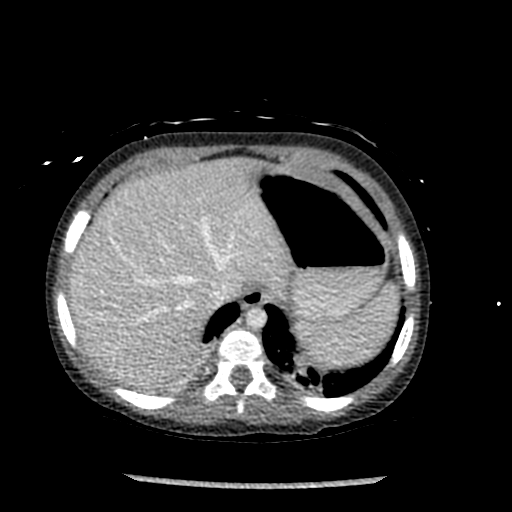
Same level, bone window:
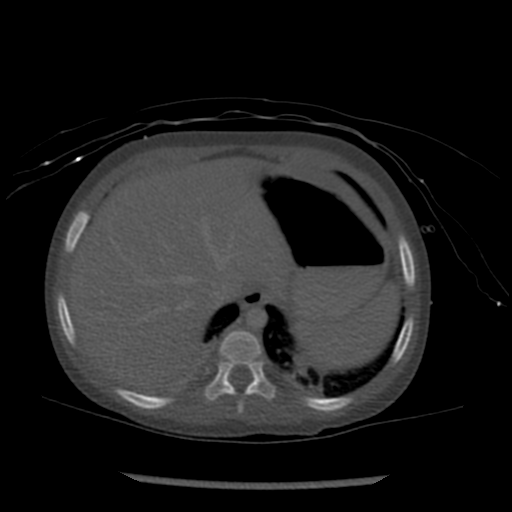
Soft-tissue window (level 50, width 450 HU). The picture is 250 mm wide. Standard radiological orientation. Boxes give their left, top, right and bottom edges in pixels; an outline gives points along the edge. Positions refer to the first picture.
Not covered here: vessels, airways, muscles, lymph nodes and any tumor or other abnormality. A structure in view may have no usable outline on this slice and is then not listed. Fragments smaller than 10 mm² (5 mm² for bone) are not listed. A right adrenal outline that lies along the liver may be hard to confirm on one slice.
CT, axial slice, boy under 2 years old, IV and oral contrast given.
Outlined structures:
- Liver: outline (238, 156) (277, 166) (257, 170) (252, 176) (251, 186) (289, 263) (285, 295) (272, 293) (256, 284) (241, 288) (206, 317) (191, 361) (165, 385) (138, 387) (107, 377) (84, 353) (68, 304) (69, 275) (82, 238) (102, 205) (125, 185) (163, 170)
- Right lung: outline (228, 304) (235, 304) (237, 306) (239, 310) (238, 315) (217, 334) (209, 338) (206, 337) (207, 328) (213, 316) (218, 310)
- Vertebral canal: left=228, top=364, right=252, bottom=389
- Esophagus: left=240, top=288, right=264, bottom=308
- Stomach: outline (261, 170) (288, 172) (340, 191) (382, 238) (390, 255) (387, 275) (379, 289) (357, 309) (326, 322) (303, 319) (293, 314) (289, 299) (290, 261) (254, 191) (254, 176)
- Left lung: left=262, top=304, right=297, bottom=370; outline (399, 323) (399, 328) (393, 342) (389, 358) (382, 369) (371, 380) (354, 391) (340, 396) (329, 397) (324, 394) (322, 381) (326, 374) (331, 371) (342, 371) (357, 367) (373, 359) (390, 341); outline (339, 173) (350, 177) (365, 191) (370, 198) (375, 210) (380, 216) (382, 224) (373, 211) (338, 175)
- Spleen: outline (390, 278) (399, 293) (399, 309) (391, 335) (382, 349) (369, 360) (353, 367) (326, 368) (315, 363) (296, 338) (292, 326) (294, 321) (330, 324) (342, 320) (365, 306)
- Bone: outline (60, 294) (62, 294) (66, 301) (66, 305) (73, 325) (75, 334) (74, 345) (69, 342) (61, 326) (57, 307) (57, 299); outline (80, 211) (86, 212) (89, 218) (75, 247) (71, 252) (68, 252) (65, 249) (66, 234) (75, 216); outline (118, 388) (150, 396) (153, 395) (158, 397) (172, 398) (173, 400) (164, 406) (158, 408) (142, 408) (134, 405) (119, 395) (115, 391); outline (234, 330) (249, 332) (257, 339) (261, 353) (254, 359) (263, 362) (261, 367) (263, 374) (269, 383) (274, 386) (274, 396) (270, 399) (256, 393) (248, 395) (244, 393) (253, 377) (250, 369) (241, 363) (236, 364) (228, 376) (228, 380) (236, 392) (235, 394) (224, 393) (213, 400) (209, 400) (204, 395) (206, 386) (214, 379) (218, 372) (219, 362) (221, 360) (227, 361) (220, 354) (219, 348) (224, 338); left=237, top=402, right=243, bottom=413; left=303, top=397, right=352, bottom=412; outline (410, 317) (413, 320) (410, 339) (402, 356) (394, 363) (392, 360) (396, 343) (405, 322); left=398, top=235, right=415, bottom=287
- Body surface (skin): outline (184, 129) (322, 132) (358, 146) (391, 177) (421, 233) (428, 262) (430, 300) (425, 342) (418, 365) (406, 387) (385, 408) (365, 419) (311, 434) (185, 437) (152, 429) (99, 405) (68, 376) (52, 342) (45, 302) (47, 260) (58, 222) (78, 187) (110, 152) (137, 138)